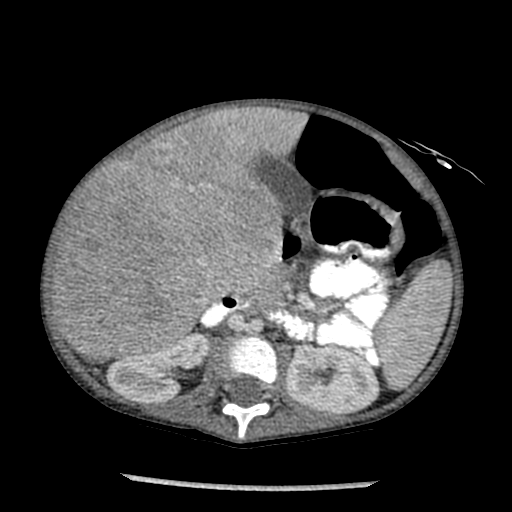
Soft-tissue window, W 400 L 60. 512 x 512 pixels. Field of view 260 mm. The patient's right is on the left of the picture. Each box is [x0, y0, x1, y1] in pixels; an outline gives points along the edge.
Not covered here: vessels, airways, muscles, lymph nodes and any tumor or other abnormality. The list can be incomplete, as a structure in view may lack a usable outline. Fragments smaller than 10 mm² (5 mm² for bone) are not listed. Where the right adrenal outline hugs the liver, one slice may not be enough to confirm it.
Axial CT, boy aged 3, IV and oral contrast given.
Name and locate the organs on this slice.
- Spinal canal: outline 241,375 248,375 258,378 261,381 264,388 263,394 259,400 250,405 240,405 233,401 228,395 228,383 232,379
- Liver: outline 248,106 283,107 304,111 308,116 301,135 287,155 263,151 253,164 255,175 281,212 282,252 277,265 244,296 234,298 221,294 214,298 188,332 162,349 100,355 72,346 64,337 54,312 53,270 62,223 82,187 109,162 152,136 204,114; outline 389,149 396,150 404,158 425,185 431,195 430,197 425,197 405,177 390,158 387,152
- Gallbladder: outline 263,152 275,154 286,159 307,183 309,188 309,201 300,211 288,212 284,210 271,191 255,173 254,164 256,159
- Spleen: outline 439,257 445,259 452,270 449,315 435,349 419,372 403,387 393,389 383,378 372,335 373,327 421,268
- Stomach: outline 320,192 353,195 375,203 386,214 392,227 393,242 387,254 371,260 354,248 337,253 318,248 310,238 308,214 312,201
- Pancreas: outline 283,266 285,266 287,270 284,282 271,297 268,299 263,299 260,296 260,292 263,287 273,275
- Duodenum: outline 218,297 277,304 297,315 312,320 315,323 315,331 308,341 298,342 289,338 279,325 260,316 249,317 241,313 230,314 217,327 206,328 200,323 200,319; outline 285,217 288,217 295,224 302,239 302,248 300,254 289,263 284,262 282,259 284,246
- Small intestine: outline 351,254 356,254 381,272 389,286 388,302 369,328 379,360 376,366 349,347 314,340 319,324 336,315 338,304 331,298 320,298 309,293 307,275 310,263 312,259
- Large intestine: outline 316,113 343,120 369,134 410,186 432,204 442,228 442,242 437,251 412,261 396,277 393,260 405,240 400,213 372,195 316,187 308,181 294,158 309,118
- Right kidney: outline 193,333 205,337 206,354 199,364 182,368 177,372 179,391 172,398 152,404 136,403 119,394 108,383 107,371 116,359 130,354 162,352
- Left kidney: outline 301,344 337,346 361,357 375,376 377,396 367,405 346,413 317,409 293,399 286,387 286,374 296,348
- Bones: outline 259,403 264,403 268,406 269,408 267,412 264,414 257,414 253,416 247,423 243,436 240,437 239,424 237,418 234,415 225,413 223,411 223,408 227,404 235,404 241,408 249,408; outline 254,337 267,343 273,350 275,356 276,374 274,379 270,382 264,381 249,373 237,371 232,365 234,362 232,357 235,354 234,350 236,347 243,340
- Skin surface: outline 247,98 305,102 393,142 407,152 424,172 453,232 463,273 462,310 453,344 428,385 404,407 381,420 285,439 252,443 225,441 137,419 106,407 71,378 50,345 40,310 41,266 52,226 75,185 110,151 149,126 197,106